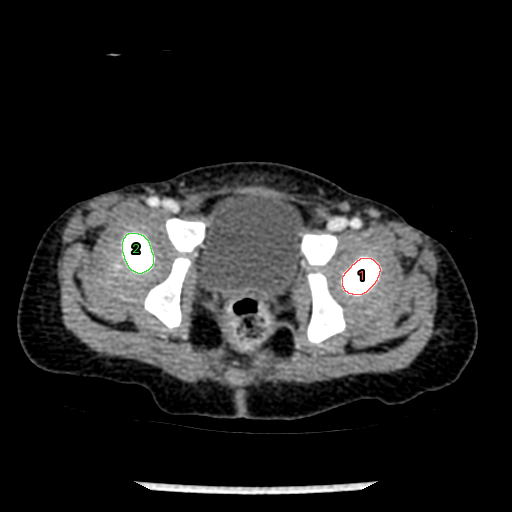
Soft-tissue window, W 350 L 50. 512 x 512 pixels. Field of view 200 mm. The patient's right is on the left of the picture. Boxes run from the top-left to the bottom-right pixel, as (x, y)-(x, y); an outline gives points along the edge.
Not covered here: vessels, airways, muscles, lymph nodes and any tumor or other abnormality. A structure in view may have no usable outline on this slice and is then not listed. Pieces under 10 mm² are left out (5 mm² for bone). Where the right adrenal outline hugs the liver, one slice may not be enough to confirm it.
Axial CT, male under 2 years old, IV and oral contrast given.
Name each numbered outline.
1: left femoral head
2: right femoral head
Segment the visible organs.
Right femoral head: (122, 233)-(153, 273)
Urinary bladder: outline (233, 196) (283, 200) (299, 213) (302, 225) (297, 266) (289, 285) (281, 293) (220, 292) (203, 286) (199, 281) (199, 265) (212, 210) (221, 200)
Rectum: (223, 294)-(273, 353)
Left femoral head: (342, 258)-(380, 294)
Other bones: outline (177, 258) (185, 258) (189, 260) (190, 263) (181, 283) (179, 294) (179, 309) (181, 314) (180, 321) (177, 326) (170, 328) (157, 316) (145, 308) (145, 300) (152, 289) (168, 278); (166, 219)-(204, 251); (302, 234)-(337, 265); (307, 273)-(345, 343)
Skin surface: outline (238, 161) (274, 162) (317, 174) (391, 208) (441, 243) (463, 276) (477, 326) (473, 353) (456, 379) (441, 389) (404, 403) (358, 402) (287, 422) (231, 421) (173, 415) (131, 385) (55, 373) (31, 360) (18, 334) (18, 304) (36, 246) (60, 214) (82, 200) (123, 186) (167, 178) (201, 166)